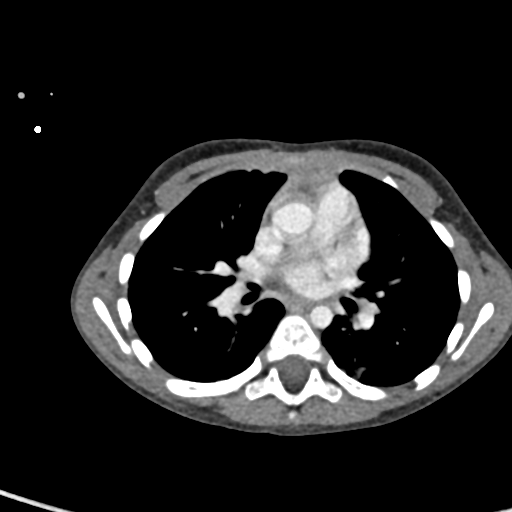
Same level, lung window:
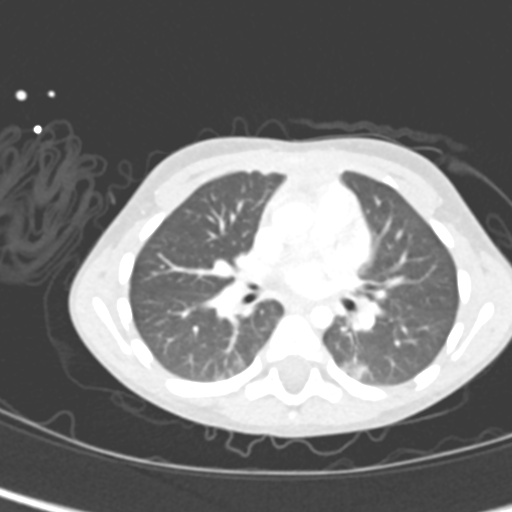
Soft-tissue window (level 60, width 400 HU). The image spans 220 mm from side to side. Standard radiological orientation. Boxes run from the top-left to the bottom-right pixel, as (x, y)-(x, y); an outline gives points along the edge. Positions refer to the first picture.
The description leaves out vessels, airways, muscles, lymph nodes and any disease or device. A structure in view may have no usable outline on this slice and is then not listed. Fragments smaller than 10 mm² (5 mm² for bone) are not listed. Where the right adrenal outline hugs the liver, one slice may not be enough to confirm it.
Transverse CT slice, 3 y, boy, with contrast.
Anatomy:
[{"structure": "right lung", "location": ["outline (255, 170) (264, 175) (282, 174) (284, 179) (263, 208) (251, 248) (239, 254) (233, 260) (234, 264) (217, 259) (210, 269) (187, 271) (199, 276) (211, 274) (232, 279) (204, 303) (233, 326) (227, 352) (234, 345) (240, 320) (248, 316) (259, 302) (276, 300) (283, 307) (283, 313) (269, 338) (246, 367) (211, 381) (186, 379) (172, 373) (157, 360) (134, 324) (128, 296) (134, 262) (165, 218) (198, 187) (225, 174)", "(248, 290)-(256, 300)"], "area": "36.6 cm²"},
{"structure": "heart", "location": ["outline (328, 181) (341, 184) (354, 197) (369, 237) (367, 256) (354, 278) (340, 292) (323, 299) (299, 295) (280, 281) (257, 278) (253, 271) (254, 248) (269, 203) (286, 188) (309, 187)"], "area": "19.4 cm²"},
{"structure": "spinal canal", "location": ["(280, 357)-(309, 389)"]},
{"structure": "esophagus", "location": ["(288, 295)-(313, 311)"]},
{"structure": "thymus", "location": ["(300, 175)-(318, 186)"]},
{"structure": "left lung", "location": ["outline (346, 171) (373, 178) (399, 193) (430, 226) (455, 264) (459, 304) (445, 343) (426, 367) (410, 379) (393, 385) (366, 382) (363, 377) (368, 369) (355, 356) (339, 365) (322, 340) (324, 332) (338, 316) (345, 319) (340, 328) (343, 332) (348, 329) (355, 333) (369, 331) (376, 317) (382, 313) (377, 300) (386, 296) (386, 290) (382, 288) (372, 293) (373, 298) (359, 293) (365, 286) (375, 283) (367, 274) (375, 247) (360, 203) (341, 179)"], "area": "28.9 cm²"},
{"structure": "bones", "location": ["outline (95, 297) (98, 298) (104, 304) (117, 332) (130, 348) (132, 341) (136, 339) (139, 340) (146, 347) (151, 355) (151, 360) (148, 363) (148, 366) (144, 365) (140, 361) (133, 350) (129, 353) (126, 353) (122, 350) (118, 341) (94, 308) (93, 299)", "(117, 298)-(131, 328)", "(119, 254)-(133, 283)", "(140, 213)-(163, 239)", "outline (257, 357) (259, 358) (261, 364) (259, 371) (238, 388) (227, 393) (209, 396) (182, 396) (172, 392) (166, 385) (166, 382) (170, 379) (197, 383) (213, 383) (228, 380) (246, 370)", "outline (272, 368) (276, 370) (283, 389) (292, 396) (296, 396) (302, 391) (309, 379) (312, 369) (314, 368) (318, 371) (322, 381) (325, 384) (339, 389) (341, 395) (334, 402) (316, 393) (308, 396) (299, 403) (287, 403) (270, 392) (253, 399) (248, 398) (245, 393) (247, 386) (255, 382) (262, 382) (268, 376)", "(267, 316)-(321, 360)", "outline (330, 360) (350, 378) (363, 385) (376, 388) (382, 391) (385, 395) (378, 399) (364, 399) (352, 394) (329, 373) (327, 365)", "(385, 177)-(398, 187)", "(415, 365)-(439, 389)", "(431, 220)-(453, 246)", "(448, 323)-(463, 352)", "outline (487, 303) (491, 303) (493, 306) (492, 314) (471, 337) (461, 354) (456, 359) (453, 359) (452, 355) (460, 348) (466, 340) (478, 318) (480, 310)", "(458, 270)-(470, 302)"]},
{"structure": "skin surface", "location": ["outline (232, 138) (290, 142) (365, 139) (398, 146) (426, 160) (448, 181) (490, 241) (510, 260) (510, 344) (470, 378) (429, 405) (382, 425) (333, 433) (274, 435) (211, 425) (166, 409) (126, 385) (93, 353) (75, 324) (71, 297) (76, 278) (108, 228) (158, 166) (190, 146)"]}]